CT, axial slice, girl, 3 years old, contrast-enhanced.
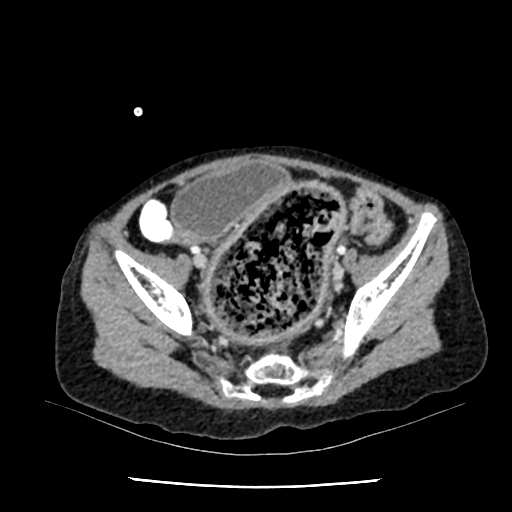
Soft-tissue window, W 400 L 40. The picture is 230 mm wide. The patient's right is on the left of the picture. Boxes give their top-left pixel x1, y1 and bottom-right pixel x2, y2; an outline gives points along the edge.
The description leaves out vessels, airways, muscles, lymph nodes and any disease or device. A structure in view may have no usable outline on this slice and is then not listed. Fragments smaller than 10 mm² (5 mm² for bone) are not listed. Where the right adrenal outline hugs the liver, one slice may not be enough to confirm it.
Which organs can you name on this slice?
Small intestine, large intestine, urinary bladder and rectum.
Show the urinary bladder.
Outline [247, 159, 262, 159, 282, 167, 291, 176, 290, 183, 249, 210, 220, 237, 189, 238, 180, 234, 171, 219, 171, 204, 175, 194, 196, 178].
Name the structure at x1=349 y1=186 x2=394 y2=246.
Large intestine.
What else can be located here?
Small intestine: x1=139 y1=198 x2=175 y2=243
Rectum: outline [306, 180, 321, 180, 334, 188, 343, 199, 347, 212, 345, 224, 329, 257, 325, 303, 313, 323, 293, 336, 259, 345, 234, 341, 214, 325, 204, 306, 203, 290, 212, 260, 223, 242, 259, 204, 290, 185]
Bones: outline [118, 250, 127, 254, 182, 295, 191, 317, 191, 332, 188, 335, 181, 334, 167, 326, 143, 302, 118, 263, 115, 255]; outline [269, 355, 286, 356, 296, 367, 306, 372, 298, 380, 299, 385, 302, 387, 311, 388, 324, 376, 331, 376, 329, 383, 320, 394, 305, 397, 295, 402, 284, 401, 284, 398, 291, 396, 293, 393, 286, 383, 273, 381, 257, 382, 251, 389, 254, 394, 259, 396, 260, 398, 258, 400, 235, 398, 225, 394, 221, 380, 233, 386, 244, 384, 249, 379, 246, 371, 253, 364]; outline [425, 212, 429, 212, 436, 220, 415, 263, 407, 277, 361, 337, 354, 351, 345, 356, 343, 352, 345, 324, 356, 292, 399, 255, 415, 233, 421, 216]
Skin surface: outline [272, 145, 297, 146, 330, 154, 423, 193, 446, 208, 464, 239, 485, 323, 487, 351, 479, 371, 459, 387, 403, 409, 310, 428, 280, 429, 244, 440, 171, 433, 116, 419, 74, 401, 64, 391, 57, 376, 55, 326, 64, 273, 88, 224, 144, 180, 180, 160, 220, 149]